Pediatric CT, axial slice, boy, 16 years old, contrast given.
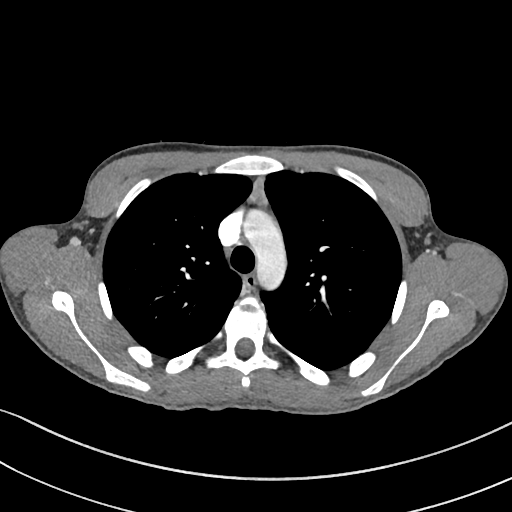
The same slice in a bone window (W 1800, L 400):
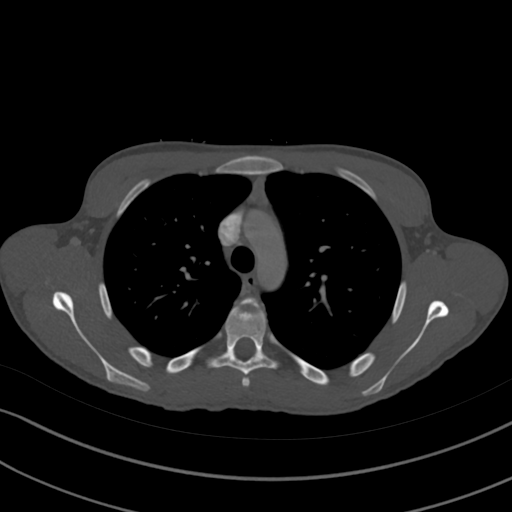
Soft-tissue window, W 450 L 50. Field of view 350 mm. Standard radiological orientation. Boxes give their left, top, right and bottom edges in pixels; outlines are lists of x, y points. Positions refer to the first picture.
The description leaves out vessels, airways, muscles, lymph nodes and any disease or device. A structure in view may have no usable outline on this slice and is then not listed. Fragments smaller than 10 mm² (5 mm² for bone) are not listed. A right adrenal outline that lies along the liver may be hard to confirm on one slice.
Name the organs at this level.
Spinal canal, right lung, left lung, thymus and esophagus.
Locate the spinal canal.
At left=236, top=338, right=253, bottom=356.
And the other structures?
Right lung: outline (175, 174) (236, 174) (251, 183) (251, 190) (217, 226) (217, 238) (225, 263) (241, 281) (241, 288) (224, 322) (208, 341) (180, 355) (166, 357) (139, 343) (114, 314) (104, 282) (104, 249) (114, 225) (134, 199) (156, 182) with a hole (183, 265) (192, 280) (187, 280) (179, 270)
Left lung: outline (282, 170) (298, 174) (320, 172) (350, 182) (379, 207) (399, 245) (401, 278) (389, 318) (364, 351) (333, 369) (321, 369) (285, 347) (270, 329) (266, 307) (260, 296) (263, 292) (276, 290) (288, 268) (284, 234) (264, 189) (266, 177) with a hole (322, 284) (326, 287) (327, 307) (319, 294)
Thymus: left=247, top=175, right=267, bottom=206
Esophagus: left=243, top=272, right=257, bottom=293
Bones: outline (56, 291) (62, 291) (69, 294) (74, 305) (74, 317) (76, 323) (81, 332) (99, 354) (115, 368) (145, 382) (149, 386) (147, 390) (144, 391) (130, 385) (110, 381) (107, 379) (106, 371) (101, 360) (77, 332) (69, 316) (64, 311) (57, 310) (53, 306) (51, 300) (54, 292); outline (100, 283) (102, 283) (105, 287) (111, 309) (110, 318) (107, 317) (104, 313) (100, 302) (98, 293) (98, 285); outline (145, 179) (149, 181) (149, 184) (129, 202) (119, 215) (116, 215) (118, 208) (127, 193) (137, 183); left=128, top=346, right=151, bottom=367; outline (196, 348) (200, 349) (193, 357) (191, 363) (185, 369) (173, 374) (168, 373) (166, 371) (166, 366) (170, 360); outline (247, 297) (254, 298) (263, 311) (265, 330) (261, 350) (268, 358) (275, 361) (277, 366) (275, 368) (256, 368) (247, 374) (228, 365) (217, 368) (208, 366) (210, 359) (216, 358) (226, 351) (226, 321) (232, 309) with a hole (241, 337) (249, 337) (255, 345) (255, 353) (244, 362) (239, 360) (234, 354) (234, 346); left=216, top=155, right=282, bottom=174; left=241, top=376, right=249, bottom=386; left=269, top=334, right=278, bottom=344; outline (289, 353) (321, 370) (327, 376) (328, 382) (325, 385) (320, 385) (314, 383) (303, 376) (300, 372) (300, 366); outline (338, 168) (348, 170) (360, 177) (373, 190) (375, 198) (354, 182) (339, 174) (337, 170); outline (367, 352) (370, 352) (374, 355) (375, 357) (373, 362) (367, 369) (359, 375) (351, 376) (349, 373) (351, 363); outline (434, 300) (442, 301) (449, 310) (448, 314) (444, 317) (434, 318) (427, 325) (419, 341) (397, 363) (396, 367) (387, 375) (379, 391) (367, 395) (362, 394) (364, 390) (377, 382) (387, 372) (385, 368) (390, 366) (418, 336) (426, 319) (428, 306); outline (402, 282) (405, 282) (406, 284) (405, 300) (399, 317) (393, 323) (392, 313) (398, 295) (398, 291)
Skin surface: outline (153, 142) (221, 146) (331, 144) (368, 150) (391, 158) (420, 179) (427, 192) (433, 218) (441, 229) (480, 244) (497, 256) (509, 278) (505, 297) (483, 331) (432, 372) (388, 397) (350, 411) (306, 415) (236, 407) (180, 410) (107, 391) (50, 358) (18, 324) (1, 294) (0, 247) (1, 243) (25, 228) (58, 224) (71, 218) (82, 203) (92, 173) (103, 161) (127, 148)